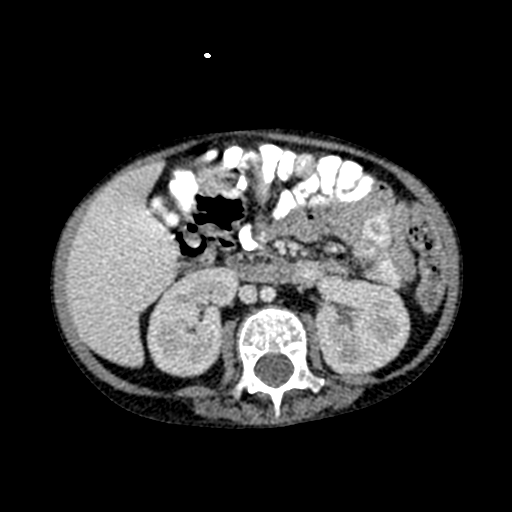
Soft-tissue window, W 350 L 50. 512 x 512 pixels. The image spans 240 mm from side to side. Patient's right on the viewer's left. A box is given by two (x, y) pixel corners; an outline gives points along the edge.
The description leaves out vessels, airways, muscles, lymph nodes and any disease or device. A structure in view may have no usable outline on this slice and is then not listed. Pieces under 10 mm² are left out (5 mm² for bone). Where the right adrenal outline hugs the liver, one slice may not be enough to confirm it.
Pediatric CT, axial slice, male, 4 years old, with intravenous and oral contrast.
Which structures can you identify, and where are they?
Liver at outline (163, 160) (163, 167) (146, 195) (145, 207) (164, 227) (177, 257) (177, 268) (172, 283) (139, 316) (144, 361) (140, 367) (132, 368) (102, 357) (83, 342) (68, 306) (64, 272) (78, 225) (95, 196) (123, 174). The right kidney is at outline (219, 268) (233, 270) (238, 278) (233, 298) (218, 308) (221, 322) (219, 355) (198, 375) (167, 373) (154, 363) (147, 342) (152, 312) (165, 292) (178, 280) (199, 270). Small intestine: outline (253, 142) (272, 143) (299, 153) (321, 152) (341, 156) (361, 164) (390, 185) (406, 203) (404, 238) (414, 254) (415, 280) (396, 289) (356, 274) (346, 278) (339, 273) (326, 272) (313, 285) (298, 291) (290, 281) (290, 263) (293, 260) (337, 258) (350, 262) (351, 252) (338, 238) (329, 235) (313, 243) (303, 243) (287, 236) (275, 237) (267, 242) (271, 252) (243, 249) (239, 232) (246, 222) (254, 221) (257, 203) (250, 192) (230, 180) (219, 161) (202, 161) (194, 168) (195, 191) (191, 204) (174, 226) (168, 226) (153, 213) (149, 201) (167, 187) (170, 173) (180, 158) (195, 158) (212, 146) (228, 143) (247, 146). The large intestine is at outline (216, 163) (221, 166) (227, 180) (247, 199) (247, 216) (238, 224) (239, 229) (232, 234) (237, 249) (232, 253) (218, 251) (212, 266) (187, 274) (178, 273) (179, 258) (168, 230) (177, 228) (190, 213) (198, 189) (195, 179) (198, 167); outline (415, 200) (420, 202) (427, 210) (442, 243) (448, 265) (445, 289) (439, 304) (431, 313) (426, 312) (415, 296) (421, 282) (420, 257) (406, 233) (408, 212) (411, 203). Duodenum: (225, 253)-(290, 283). The left kidney is at outline (326, 275) (338, 275) (347, 282) (360, 280) (383, 285) (401, 299) (409, 320) (409, 335) (402, 349) (388, 363) (364, 373) (339, 372) (327, 363) (316, 326) (317, 314) (325, 303) (318, 282). Bones at outline (268, 308) (285, 310) (297, 318) (304, 331) (307, 369) (314, 377) (324, 382) (316, 391) (310, 387) (293, 387) (285, 390) (281, 395) (277, 413) (272, 397) (268, 393) (262, 391) (251, 393) (246, 385) (238, 388) (244, 375) (239, 334) (249, 317) with a hole (272, 351) (286, 354) (294, 365) (291, 377) (278, 388) (267, 386) (253, 373) (256, 360). Skin surface at outline (266, 127) (310, 130) (359, 144) (404, 167) (435, 193) (453, 221) (463, 262) (461, 300) (449, 335) (430, 365) (403, 389) (377, 403) (334, 417) (282, 427) (221, 429) (165, 423) (132, 413) (109, 399) (83, 374) (60, 337) (50, 301) (50, 270) (59, 234) (83, 196) (104, 175) (134, 154) (183, 136).